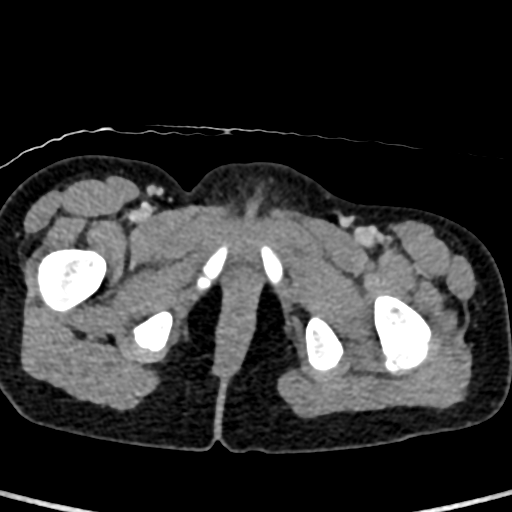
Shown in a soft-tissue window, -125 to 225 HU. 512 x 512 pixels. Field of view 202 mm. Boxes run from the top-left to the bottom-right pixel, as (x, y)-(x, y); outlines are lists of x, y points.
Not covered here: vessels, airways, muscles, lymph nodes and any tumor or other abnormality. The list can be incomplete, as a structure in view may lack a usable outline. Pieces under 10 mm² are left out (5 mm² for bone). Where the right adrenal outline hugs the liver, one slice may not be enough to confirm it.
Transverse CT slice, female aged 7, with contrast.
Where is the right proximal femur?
Outline (61, 250) (90, 251) (97, 254) (105, 264) (104, 273) (97, 288) (85, 298) (65, 309) (57, 309) (46, 301) (38, 277) (43, 260) (49, 254).
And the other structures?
Left proximal femur: outline (382, 296) (394, 298) (412, 309) (424, 321) (429, 330) (427, 353) (414, 366) (398, 371) (389, 371) (386, 366) (386, 356) (383, 352) (382, 341) (375, 320) (375, 302) (377, 298)
Other bones: outline (163, 311) (169, 313) (172, 318) (171, 326) (165, 344) (156, 351) (152, 351) (148, 348) (141, 347) (135, 340) (134, 329) (151, 317); (198, 247)-(226, 288); (262, 247)-(281, 282); outline (313, 318) (320, 319) (329, 327) (342, 348) (342, 354) (337, 363) (333, 367) (326, 370) (315, 368) (309, 361) (306, 343) (306, 328) (308, 323)
Skin surface: outline (82, 154) (109, 154) (148, 162) (163, 169) (186, 190) (204, 174) (224, 164) (275, 162) (294, 168) (330, 192) (351, 200) (417, 208) (463, 226) (489, 251) (510, 289) (510, 294) (506, 293) (511, 321) (511, 388) (507, 397) (510, 401) (486, 420) (458, 431) (377, 447) (303, 455) (238, 453) (220, 449) (150, 449) (72, 435) (26, 419) (1, 399) (0, 392) (1, 198) (37, 170)